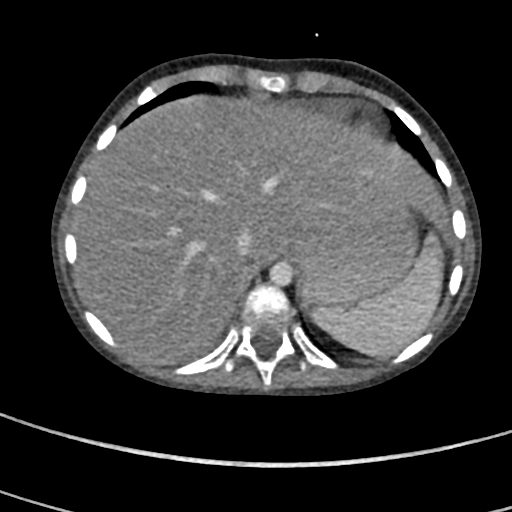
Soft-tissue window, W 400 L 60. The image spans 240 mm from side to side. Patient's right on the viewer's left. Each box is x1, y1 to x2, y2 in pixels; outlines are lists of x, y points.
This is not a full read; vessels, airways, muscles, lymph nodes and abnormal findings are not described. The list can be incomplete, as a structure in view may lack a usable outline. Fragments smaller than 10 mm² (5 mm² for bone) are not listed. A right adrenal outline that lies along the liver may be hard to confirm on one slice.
Axial CT image, 4 y, female, with contrast.
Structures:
- Liver: outline [189, 95, 222, 96, 306, 108, 397, 144, 415, 160, 439, 191, 447, 208, 453, 245, 448, 246, 431, 220, 411, 207, 400, 203, 373, 207, 321, 231, 297, 251, 251, 261, 241, 274, 213, 340, 202, 352, 182, 359, 153, 358, 136, 353, 107, 328, 89, 298, 78, 257, 80, 215, 96, 166, 108, 146, 135, 120, 163, 104]; 123.8 cm²
- Right lung: outline [187, 82, 201, 82, 208, 84, 208, 86, 187, 95, 176, 97, 174, 99, 170, 99, 162, 103, 159, 103, 154, 107, 140, 113, 137, 116, 134, 116, 134, 113, 140, 107, 147, 104, 151, 100, 157, 98, 167, 90, 179, 84, 185, 84]; 1.6 cm²
- Spinal canal: x1=250 y1=325 x2=281 y2=354
- Stomach: outline [385, 205, 404, 207, 416, 223, 417, 250, 403, 276, 381, 291, 348, 303, 327, 302, 309, 296, 304, 284, 301, 252, 320, 234]; 18.5 cm²
- Spleen: outline [432, 230, 437, 235, 443, 255, 439, 300, 424, 330, 401, 352, 390, 356, 364, 353, 334, 338, 311, 318, 309, 310, 312, 307, 339, 314, 401, 283, 412, 271]; 15.7 cm²
- Left lung: outline [394, 116, 397, 117, 421, 143, 431, 161, 432, 168, 430, 168, 419, 157, 415, 155, 407, 147, 405, 147, 398, 140, 398, 136, 394, 130, 394, 124, 392, 122, 392, 118]; 1.5 cm²
- Bones: x1=65 y1=235 x2=76 y2=262; x1=72 y1=177 x2=85 y2=203; x1=86 y1=312 x2=113 y2=344; x1=97 y1=126 x2=115 y2=149; x1=138 y1=87 x2=155 y2=103; outline [232, 330, 236, 332, 237, 339, 227, 352, 223, 361, 219, 365, 204, 371, 189, 374, 177, 372, 177, 370, 180, 368, 201, 359, 214, 351, 221, 345]; outline [247, 326, 250, 328, 250, 345, 255, 352, 255, 357, 260, 362, 272, 362, 276, 358, 276, 353, 283, 342, 284, 333, 287, 335, 289, 342, 293, 348, 292, 353, 285, 354, 275, 363, 271, 371, 270, 381, 268, 384, 265, 382, 258, 368, 257, 363, 249, 355, 239, 354, 237, 352, 238, 348, 243, 341, 242, 332, 244, 328]; x1=249 y1=287 x2=286 y2=313; x1=261 y1=75 x2=284 y2=91; outline [297, 327, 301, 329, 303, 334, 314, 347, 335, 364, 334, 367, 325, 367, 319, 364, 314, 364, 308, 360, 305, 351, 295, 337, 294, 331]; x1=394 y1=107 x2=420 y2=134; outline [428, 334, 430, 334, 431, 337, 429, 341, 420, 350, 401, 361, 395, 361, 408, 346]; x1=436 y1=159 x2=451 y2=186; x1=449 y1=266 x2=462 y2=294; x1=452 y1=210 x2=465 y2=238
- Skin surface: outline [199, 54, 332, 58, 356, 62, 398, 84, 440, 128, 473, 193, 481, 232, 481, 261, 475, 294, 462, 322, 419, 364, 387, 381, 348, 393, 305, 397, 216, 395, 163, 387, 141, 379, 102, 356, 79, 332, 60, 296, 52, 261, 52, 216, 64, 178, 95, 122, 128, 84, 162, 63]